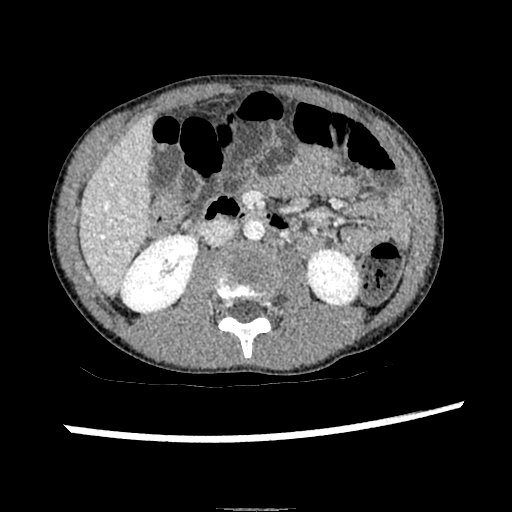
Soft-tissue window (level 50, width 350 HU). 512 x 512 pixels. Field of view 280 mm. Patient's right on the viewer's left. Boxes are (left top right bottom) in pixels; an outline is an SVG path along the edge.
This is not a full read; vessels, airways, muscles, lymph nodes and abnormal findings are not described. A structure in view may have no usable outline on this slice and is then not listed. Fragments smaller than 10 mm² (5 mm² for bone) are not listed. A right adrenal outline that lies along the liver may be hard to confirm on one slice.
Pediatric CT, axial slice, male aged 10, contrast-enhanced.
Anatomy:
| Organ or tissue | Where |
|---|---|
| Vertebral canal | (231 299 259 323) |
| Liver | outline M147 116H153L147 170L150 187L148 224L143 240L119 281L117 294L111 296L96 283L82 251L81 201L90 178L104 158L138 120Z |
| Duodenum | outline M219 194L232 196L250 210H268L278 213L285 217L291 223L292 227L289 230H275L255 218L245 221L239 227L220 218L206 223L195 231L194 227L196 221L205 203Z |
| Small bowel | outline M252 89H267L332 108L355 118L378 138L396 163L405 184L409 220L407 250L392 240L378 239L359 255L327 246L314 250L306 259L290 240L289 234L294 227L291 218L300 222L301 232L311 237L326 238L339 247L343 243L339 231L341 225L375 226L378 222L374 219L354 220L342 213L346 207L372 196L377 190L373 185L362 187L353 201L343 195L275 197L256 189L245 191L240 199L227 192H219L202 203L195 219L189 218L186 202L178 191L163 189L151 194L149 166L155 119L174 108L192 105L215 115L225 126L234 127L238 103L233 95Z; (304 207 334 228) |
| Large bowel | outline M166 191L176 192L182 198L185 206V215L180 224L173 231L150 242L138 252L149 230L153 199L156 194Z; outline M222 97L231 98L235 100V124L232 126L227 125L215 113L201 109L197 106L198 104L203 102Z; (359 241 405 305) |
| Right kidney | outline M175 235L191 236L197 244V252L183 291L170 305L157 311L141 312L130 308L121 296V284L127 269L147 247L163 238Z |
| Left kidney | (308 249 359 305) |
| Bone | outline M219 279H223L231 291H233L239 286H243L246 287L250 292L253 291L255 294L239 296L236 295L227 298L222 297L214 287V285Z; outline M226 317H231L240 323H249L259 317H264L269 322V331L258 333L253 338L251 355L248 358L244 356L239 338L233 332L223 331L218 327L219 323Z |
| Body surface (skin) | outline M214 74L282 75L329 84L383 111L410 136L423 154L437 184L443 209V244L439 264L419 306L397 330L373 347L304 375L179 373L141 361L113 345L84 318L64 290L50 256L48 215L56 180L73 145L95 120L112 108L167 84Z |